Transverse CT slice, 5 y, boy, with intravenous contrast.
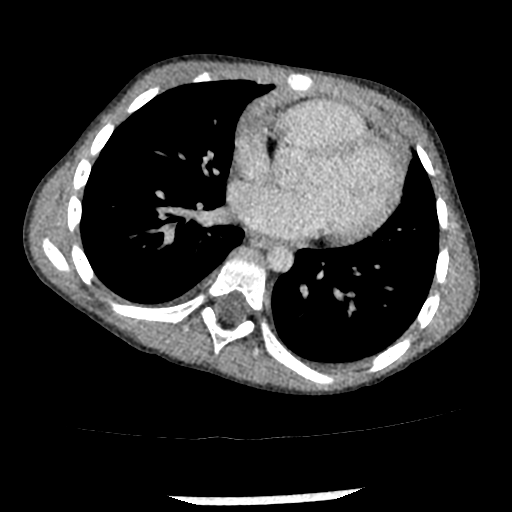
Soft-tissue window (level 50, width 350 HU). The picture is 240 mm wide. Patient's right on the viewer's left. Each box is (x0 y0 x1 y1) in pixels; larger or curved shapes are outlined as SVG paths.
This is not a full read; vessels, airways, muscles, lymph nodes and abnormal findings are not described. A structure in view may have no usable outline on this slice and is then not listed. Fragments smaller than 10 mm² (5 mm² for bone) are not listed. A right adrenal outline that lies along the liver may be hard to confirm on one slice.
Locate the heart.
Outline M314 98L337 100L357 111L388 139L403 165L401 189L388 216L367 235L342 245L304 244L263 233L241 221L233 213L228 200L236 144L243 132L256 119L276 108Z.
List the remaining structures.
- Spinal canal: (217 292 246 322)
- Thymus: outline M279 90L296 91L307 95L306 97L293 99L278 105L258 115L237 136L236 133L238 124L247 107L258 98Z; outline M361 109L367 110L385 122L402 139L407 148L408 153L407 165L404 163L400 154L389 138L362 112Z
- Esophagus: (249 233 276 247)
- Left lung: outline M415 155L433 191L438 229L435 268L417 314L400 335L370 355L350 361H318L299 355L282 340L274 323L272 291L276 281L293 266L296 253L303 248H343L372 237L402 202L406 175Z with a hole M301 283L310 290L306 300L297 288Z with a hole M333 285L356 293L354 301L358 310L349 319L345 311L347 302H339L333 296Z
- Bones: (43 239 68 270); (67 196 81 230); outline M74 246H77L82 251L92 270V276L89 280V283H86L81 278L73 262L72 249Z; (73 159 90 189); (90 124 113 154); outline M199 296L203 297L201 302L180 320L175 322L133 318L122 315L113 308V304L144 308H165L184 304Z; (128 88 157 112); (195 73 209 81); outline M207 307H209L213 311L215 317V324L223 331H233L245 321H250L253 324V328L245 335L228 341L216 352L214 339L202 315V312Z; outline M234 260H240L250 265L253 264L263 271L264 290L259 309L253 308L248 303L245 295L238 289L235 288L221 295H213L210 292V289L216 281L222 268L227 263Z; outline M263 324L266 326L277 341L292 356L310 369L327 376L332 380L327 383L315 382L304 377L276 359L269 352L266 346V341L264 338L262 328Z; (288 75 311 89); outline M404 340H407L409 342V345L407 349L397 359L381 369L375 371L371 370L374 365V360L381 353Z; (417 146 434 174); (418 295 439 327); (436 250 448 282); (437 198 447 228)
- Skin surface: outline M190 54L227 55L368 79L401 93L424 113L442 144L477 253V297L468 317L455 333L410 365L366 387L328 395L278 393L184 367L142 351L99 325L40 279L28 260L23 239L26 211L38 184L132 78L157 62Z